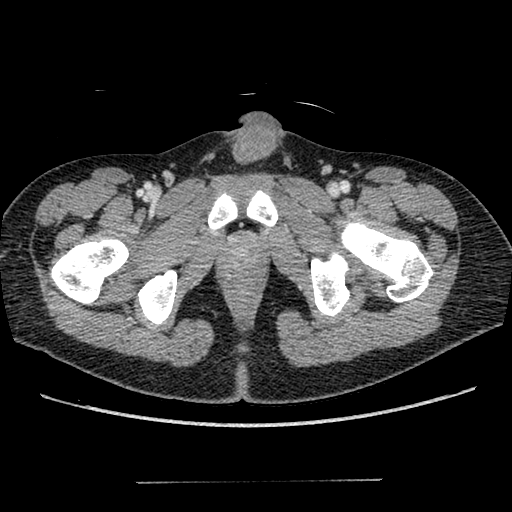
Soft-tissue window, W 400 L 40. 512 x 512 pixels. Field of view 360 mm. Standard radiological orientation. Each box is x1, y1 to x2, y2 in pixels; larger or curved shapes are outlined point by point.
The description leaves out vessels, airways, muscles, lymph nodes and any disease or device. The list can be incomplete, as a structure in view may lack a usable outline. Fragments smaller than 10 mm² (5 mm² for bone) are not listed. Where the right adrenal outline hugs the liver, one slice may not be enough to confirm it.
CT, axial slice, boy aged 15, with intravenous and oral contrast.
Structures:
| Label | Position |
|---|---|
| Rectum | x1=234 y1=275 x2=258 y2=298 |
| Prostate | x1=223 y1=231 x2=261 y2=270 |
| Right proximal femur | outline [106, 240, 117, 240, 122, 243, 127, 249, 127, 258, 122, 265, 103, 278, 98, 297, 93, 302, 83, 303, 71, 298, 53, 280, 52, 268, 72, 248, 84, 243] |
| Left proximal femur | outline [351, 223, 361, 224, 397, 240, 414, 243, 433, 271, 433, 276, 425, 289, 408, 301, 397, 302, 390, 298, 386, 293, 387, 287, 397, 284, 398, 280, 365, 263, 343, 243, 344, 230] |
| Other bones | x1=138 y1=270 x2=177 y2=324; x1=208 y1=193 x2=237 y2=229; x1=247 y1=190 x2=277 y2=225; x1=310 y1=253 x2=349 y2=316 |
| Skin surface | outline [256, 111, 269, 114, 291, 132, 323, 146, 346, 152, 380, 152, 410, 158, 438, 168, 459, 181, 480, 201, 510, 239, 510, 295, 499, 324, 425, 365, 369, 389, 325, 401, 276, 407, 249, 403, 191, 405, 137, 395, 18, 342, 1, 295, 1, 217, 25, 186, 65, 162, 103, 154, 162, 152, 202, 134, 228, 130, 246, 114] |